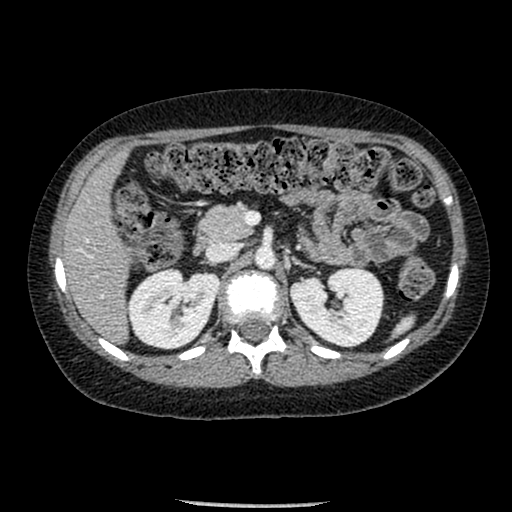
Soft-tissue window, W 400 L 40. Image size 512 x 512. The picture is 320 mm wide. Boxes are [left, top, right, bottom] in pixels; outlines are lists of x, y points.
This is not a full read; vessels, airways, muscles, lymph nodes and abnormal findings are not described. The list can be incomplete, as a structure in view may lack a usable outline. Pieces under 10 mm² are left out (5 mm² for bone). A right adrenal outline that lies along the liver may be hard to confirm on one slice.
Transverse CT slice, male, 11 years old, IV contrast given.
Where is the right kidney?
Outline 169,269 178,270 185,281 192,274 213,273 219,283 207,321 197,336 184,345 166,349 148,345 134,334 129,318 129,303 132,293 142,280; area 21.6 cm².
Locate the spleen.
Outline 408,314 412,314 414,316 414,322 412,326 397,337 393,339 388,339 387,337 395,325 404,316; area 1.4 cm².
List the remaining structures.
Liver: outline 127,148 129,153 113,182 109,197 110,219 129,259 124,289 127,341 121,345 102,335 79,310 66,277 64,241 70,213 91,173 105,159; area 32.5 cm²
Large bowel: outline 128,182 140,186 159,207 175,219 179,226 181,253 176,261 167,267 145,271 133,257 118,229 113,202 119,188; outline 273,137 358,144 400,154 422,169 434,190 433,201 427,207 419,208 405,193 394,191 385,181 372,190 358,186 339,189 330,185 301,185 283,193 196,193 182,189 168,179 152,176 143,160 146,153 168,144 223,143; [397, 256, 435, 302]; area 71.9 cm²
Duodenum: [193, 232, 206, 255]
Pancreas: [198, 202, 255, 242]; area 6.7 cm²
Vertebral canal: [241, 322, 266, 341]
Small bowel: outline 306,188 331,192 361,191 391,197 401,206 420,214 426,220 429,232 425,240 412,250 380,263 332,265 307,259 300,252 298,234 308,228 313,210 308,206 287,205 278,199; area 32.0 cm²
Left kidney: outline 347,268 360,268 372,273 382,291 382,309 374,331 354,346 337,345 317,335 303,323 290,298 293,284 309,278 324,282 332,273; area 21.4 cm²
Left adrenal: [291, 257, 314, 269]
Bone: [56, 261, 65, 287]; [100, 340, 126, 359]; [181, 347, 203, 359]; [227, 274, 275, 313]; outline 274,328 277,330 277,333 285,346 282,350 274,350 267,352 262,357 259,365 259,370 257,372 253,370 251,362 243,353 238,351 230,351 229,349 230,340 232,334 234,333 239,337 242,342 255,347 264,342; [313, 346, 338, 357]; [385, 340, 407, 357]; [447, 267, 457, 295]
Body surface (skin): outline 233,88 324,90 389,106 430,131 462,169 479,206 487,235 487,300 481,321 462,352 440,375 418,391 380,407 328,417 178,419 144,415 98,403 80,392 54,361 34,317 27,279 32,226 53,175 88,133 126,110 175,96